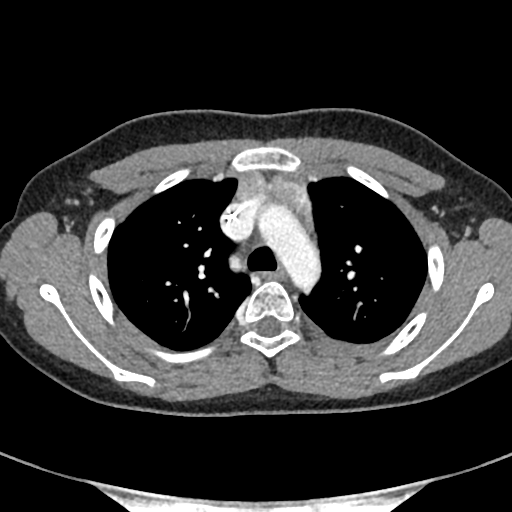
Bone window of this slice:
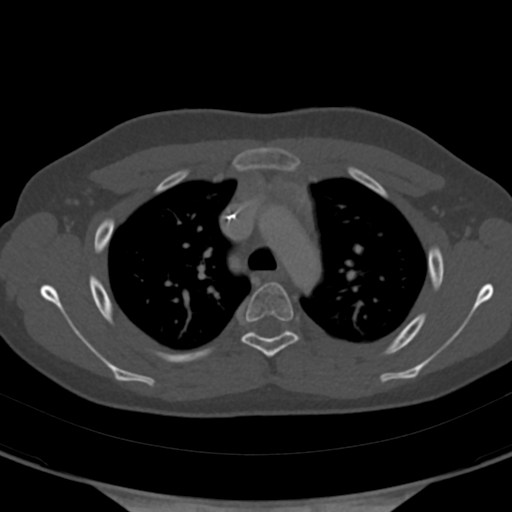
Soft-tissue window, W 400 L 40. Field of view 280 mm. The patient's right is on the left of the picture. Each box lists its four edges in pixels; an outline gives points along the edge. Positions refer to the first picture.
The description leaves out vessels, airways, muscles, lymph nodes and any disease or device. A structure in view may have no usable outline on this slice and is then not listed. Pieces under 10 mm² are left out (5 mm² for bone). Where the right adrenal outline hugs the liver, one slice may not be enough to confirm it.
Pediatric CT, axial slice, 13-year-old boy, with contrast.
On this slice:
The right lung is at outline (191, 180) (213, 184) (225, 180) (235, 182) (233, 194) (217, 216) (217, 223) (231, 243) (225, 258) (227, 269) (235, 276) (242, 274) (247, 277) (250, 288) (225, 326) (210, 341) (190, 349) (174, 349) (143, 331) (116, 302) (108, 274) (108, 248) (116, 229) (143, 204) with a hole (210, 246) (212, 254) (204, 259) (208, 277) (199, 280) (195, 267) (201, 261) (203, 251) with a hole (209, 285) (220, 293) (218, 300) (205, 291) with a hole (184, 288) (190, 293) (192, 318) (180, 335) (187, 317) (181, 297). Thymus: outline (249, 172) (268, 176) (275, 176) (282, 173) (288, 174) (302, 181) (310, 201) (312, 231) (306, 227) (303, 220) (281, 198) (271, 193) (261, 192) (242, 200) (237, 199) (235, 193) (238, 183) (241, 177). Spinal canal at outline (266, 316) (273, 316) (279, 321) (281, 328) (280, 331) (277, 335) (273, 337) (265, 337) (258, 332) (258, 322). Esophagus: left=257, top=267, right=286, bottom=280. Left lung: outline (328, 178) (349, 178) (390, 202) (409, 223) (425, 254) (425, 279) (409, 312) (392, 331) (373, 341) (348, 341) (329, 335) (300, 304) (301, 297) (309, 296) (322, 278) (322, 255) (310, 190) (313, 184) with a hole (356, 243) (363, 248) (359, 254) (353, 251) with a hole (349, 269) (357, 272) (352, 280) (345, 277). Bones at outline (44, 284) (49, 284) (56, 290) (59, 296) (59, 300) (73, 325) (98, 353) (110, 363) (123, 370) (152, 378) (154, 380) (153, 385) (151, 386) (142, 381) (122, 381) (116, 379) (114, 377) (113, 372) (74, 332) (59, 308) (52, 302) (42, 297) (39, 290) (40, 287); outline (91, 275) (93, 275) (102, 284) (108, 295) (112, 306) (112, 323) (110, 323) (101, 314) (93, 300) (89, 287) (89, 278); outline (105, 219) (113, 220) (113, 230) (104, 248) (100, 252) (96, 252) (94, 249) (95, 232) (98, 226); left=155, top=170, right=188, bottom=192; outline (205, 349) (210, 350) (206, 355) (183, 362) (168, 361) (156, 353) (162, 352) (165, 354) (186, 354); outline (262, 147) (282, 148) (296, 157) (299, 160) (299, 163) (293, 170) (285, 170) (274, 167) (257, 167) (238, 170) (233, 165) (232, 163) (238, 154) (245, 150); outline (285, 330) (293, 332) (299, 338) (295, 342) (288, 344) (271, 356) (267, 356) (260, 350) (244, 343) (241, 340) (241, 337) (249, 331) (252, 331) (262, 337) (272, 338) (278, 336); outline (269, 282) (276, 282) (287, 294) (293, 311) (292, 317) (286, 321) (282, 321) (274, 315) (266, 313) (255, 321) (247, 322) (245, 316) (250, 298) (258, 288); outline (349, 167) (354, 167) (373, 178) (385, 190) (387, 196) (380, 194) (354, 178) (348, 172); outline (486, 283) (490, 283) (493, 286) (494, 291) (492, 296) (488, 300) (482, 302) (475, 309) (461, 331) (431, 359) (418, 372) (417, 375) (412, 378) (398, 378) (389, 379) (384, 382) (381, 381) (380, 376) (383, 373) (407, 370) (422, 362) (440, 348) (459, 328) (468, 316) (474, 304) (477, 293) (480, 288); outline (422, 313) (425, 314) (425, 319) (415, 336) (406, 345) (397, 351) (388, 354) (384, 353) (398, 334) (416, 316); outline (436, 246) (439, 249) (443, 259) (443, 278) (439, 287) (435, 290) (429, 274) (428, 252) (432, 247). The skin surface is at outline (330, 106) (368, 110) (412, 126) (510, 192) (510, 363) (439, 397) (400, 407) (317, 415) (180, 417) (120, 409) (91, 401) (47, 377) (1, 341) (0, 226) (14, 211) (26, 185) (43, 168) (111, 128) (147, 114) (209, 108) (266, 115).